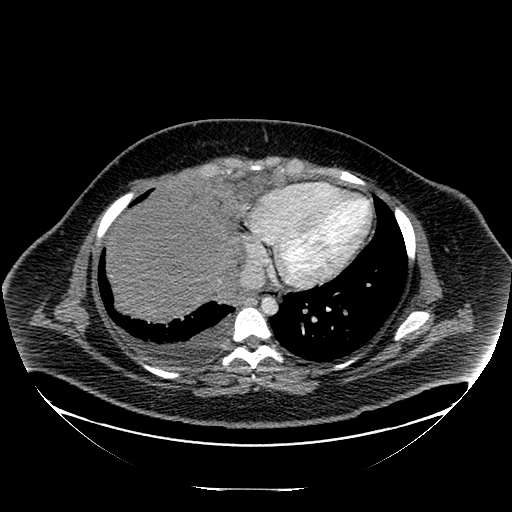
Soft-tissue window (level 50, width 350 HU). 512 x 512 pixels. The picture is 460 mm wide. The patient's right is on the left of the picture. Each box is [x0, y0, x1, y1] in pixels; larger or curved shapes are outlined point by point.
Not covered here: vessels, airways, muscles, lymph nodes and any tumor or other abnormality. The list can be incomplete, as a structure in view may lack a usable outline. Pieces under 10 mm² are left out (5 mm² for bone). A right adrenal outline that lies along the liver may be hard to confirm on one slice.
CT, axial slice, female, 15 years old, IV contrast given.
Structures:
- Spinal canal: [245, 335, 259, 347]
- Right lung: outline 101,263 103,264 106,280 112,293 113,308 119,314 131,320 141,320 149,325 161,324 167,328 175,320 181,322 187,316 192,318 194,312 209,302 215,302 220,306 229,306 232,309 216,323 201,329 187,339 162,340 158,342 149,336 145,339 137,337 119,325 109,315 105,307 99,287 99,267
- Left lung: outline 377,198 393,214 406,252 404,286 396,304 377,331 364,344 345,355 317,360 293,353 277,339 271,325 272,317 278,313 285,296 331,282 355,260 375,236 with a hole 367,281 372,284 369,288 364,285 with a hole 335,291 341,292 333,298 332,294 with a hole 305,301 309,303 307,316 301,311 with a hole 325,305 329,305 333,310 325,312 with a hole 343,307 349,311 347,316 340,311 with a hole 311,315 319,319 315,324 310,321 with a hole 303,319 307,333 305,336 301,334 300,327 296,325
- Heart: outline 308,181 329,182 365,194 373,211 367,239 337,274 318,285 304,289 246,288 240,280 240,217 243,208 265,190
- Left breast: outline 389,179 444,184 468,197 487,221 494,237 498,253 494,274 486,282 474,286 451,280 439,261 424,224 385,182
- Bones: outline 127,194 131,194 132,196 126,206 115,217 106,230 99,236 98,228 107,210 118,199; outline 146,366 177,375 174,377 164,377 152,372; outline 263,345 278,352 281,356 281,359 277,361 272,356 267,355 261,359 254,368 251,367 250,364 241,357 235,357 225,365 223,362 223,360 236,348 242,347 251,353 256,351 260,346; [234, 308, 270, 341]; [252, 166, 259, 169]; [337, 363, 348, 367]; outline 343,172 347,172 356,177 361,180 362,183 355,183 342,179 341,176; outline 414,312 425,312 428,315 428,318 417,328 409,331 402,337 397,339 395,337 397,335 399,328; outline 397,209 407,217 412,226 415,238 415,248 413,256 410,256 407,251 405,239 396,216
- Skin surface: outline 211,118 286,120 331,128 366,142 422,176 459,190 474,202 498,241 511,255 511,287 492,355 471,385 439,387 383,409 332,423 282,429 223,429 162,421 132,413 26,367 1,293 2,281 13,264 64,215 95,177 129,146 164,128